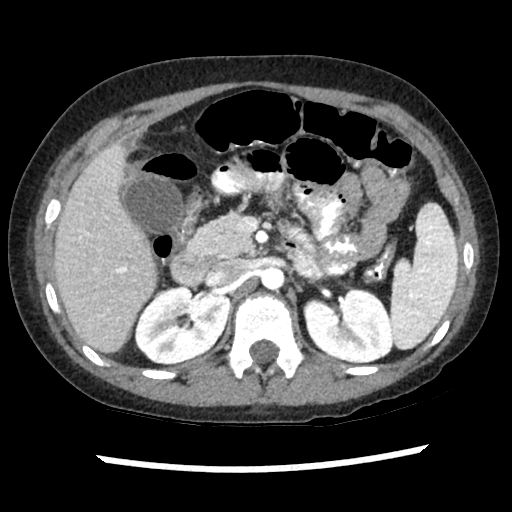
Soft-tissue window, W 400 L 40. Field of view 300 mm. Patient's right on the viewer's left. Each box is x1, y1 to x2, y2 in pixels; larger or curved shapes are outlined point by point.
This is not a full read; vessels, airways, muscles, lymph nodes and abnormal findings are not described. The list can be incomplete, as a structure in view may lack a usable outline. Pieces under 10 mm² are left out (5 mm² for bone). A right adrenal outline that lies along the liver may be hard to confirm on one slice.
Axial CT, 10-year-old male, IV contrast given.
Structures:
[{"structure": "spinal canal", "location": ["x1=250 y1=339 x2=278 y2=363"]},
{"structure": "liver", "location": ["outline [117, 144, 125, 147, 124, 171, 117, 188, 117, 200, 147, 241, 157, 286, 140, 308, 125, 346, 107, 354, 87, 344, 74, 330, 66, 314, 55, 275, 54, 242, 73, 183, 100, 152]"]},
{"structure": "gallbladder", "location": ["outline [142, 175, 165, 179, 179, 191, 182, 199, 182, 214, 181, 220, 175, 229, 164, 233, 145, 231, 132, 220, 124, 209, 120, 201, 122, 184, 131, 178]"]},
{"structure": "spleen", "location": ["outline [430, 202, 441, 207, 451, 228, 457, 249, 457, 278, 447, 307, 434, 328, 418, 344, 402, 349, 394, 341, 391, 326, 394, 266, 402, 257, 410, 263, 413, 261, 418, 240, 416, 216, 421, 207]"]},
{"structure": "pancreas", "location": ["x1=186 y1=212 x2=259 y2=257"]},
{"structure": "duodenum", "location": ["x1=169 y1=250 x2=216 y2=286", "x1=280 y1=239 x2=299 y2=253"]},
{"structure": "small intestine", "location": ["x1=129 y1=151 x2=200 y2=181", "outline [300, 136, 320, 138, 332, 145, 349, 172, 358, 173, 364, 165, 375, 164, 391, 178, 405, 176, 411, 188, 397, 218, 386, 225, 386, 238, 376, 256, 359, 262, 348, 271, 319, 279, 305, 279, 295, 270, 288, 255, 300, 251, 300, 242, 278, 232, 276, 214, 256, 194, 240, 192, 222, 196, 214, 193, 209, 184, 211, 171, 234, 153, 255, 147, 266, 147, 280, 153, 289, 141]"]},
{"structure": "large intestine", "location": ["outline [194, 184, 208, 193, 211, 203, 199, 216, 195, 228, 183, 247, 175, 252, 167, 265, 159, 266, 154, 259, 150, 246, 150, 239, 155, 235, 172, 233, 179, 228, 183, 219, 186, 196]", "outline [252, 86, 278, 89, 303, 99, 371, 115, 379, 120, 379, 127, 387, 129, 393, 138, 401, 136, 415, 147, 413, 165, 398, 176, 389, 175, 371, 161, 354, 168, 334, 145, 310, 134, 292, 137, 278, 147, 255, 144, 225, 154, 214, 153, 193, 133, 191, 125, 194, 118, 212, 100]", "outline [393, 235, 397, 238, 397, 246, 391, 263, 387, 269, 385, 280, 376, 285, 368, 285, 364, 283, 361, 279, 363, 269, 367, 265, 371, 264, 378, 257, 388, 239]"]},
{"structure": "right kidney", "location": ["outline [174, 287, 188, 288, 194, 300, 208, 293, 226, 296, 230, 300, 227, 319, 215, 343, 207, 351, 176, 363, 157, 363, 137, 345, 135, 329, 141, 313, 154, 297]"]},
{"structure": "left kidney", "location": ["outline [354, 288, 374, 294, 389, 319, 392, 347, 388, 353, 373, 361, 351, 362, 329, 355, 313, 342, 306, 326, 304, 305, 311, 299, 319, 299, 328, 304, 337, 320, 342, 322, 340, 302, 343, 296]"]},
{"structure": "bones", "location": ["x1=46 y1=200 x2=59 y2=223", "x1=46 y1=284 x2=58 y2=310", "x1=83 y1=346 x2=103 y2=365", "x1=143 y1=370 x2=174 y2=379", "outline [265, 296, 281, 302, 288, 311, 292, 335, 301, 359, 293, 374, 286, 377, 284, 370, 276, 361, 280, 348, 270, 339, 258, 339, 250, 345, 248, 350, 252, 359, 251, 364, 238, 377, 230, 361, 236, 334, 236, 314, 247, 299, 252, 300]", "x1=347 y1=366 x2=377 y2=375", "x1=431 y1=321 x2=448 y2=344", "x1=463 y1=244 x2=473 y2=268"]},
{"structure": "skin surface", "location": ["outline [254, 54, 309, 54, 368, 64, 407, 81, 441, 112, 479, 166, 495, 207, 499, 261, 487, 315, 471, 342, 431, 380, 403, 396, 345, 417, 295, 425, 245, 427, 183, 423, 117, 411, 84, 394, 63, 377, 39, 351, 22, 322, 8, 270, 8, 227, 16, 189, 31, 157, 53, 124, 81, 95, 103, 80, 125, 70, 163, 60]"]}]